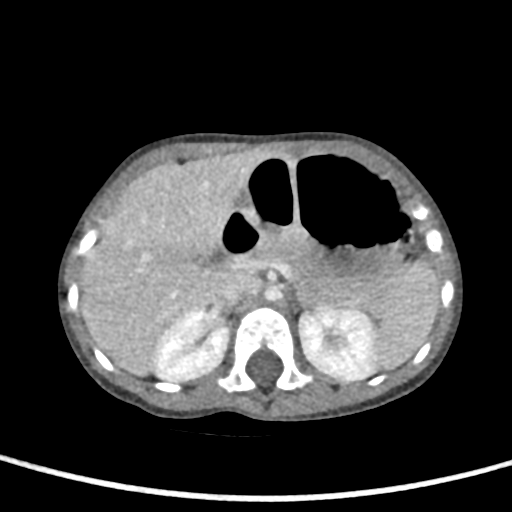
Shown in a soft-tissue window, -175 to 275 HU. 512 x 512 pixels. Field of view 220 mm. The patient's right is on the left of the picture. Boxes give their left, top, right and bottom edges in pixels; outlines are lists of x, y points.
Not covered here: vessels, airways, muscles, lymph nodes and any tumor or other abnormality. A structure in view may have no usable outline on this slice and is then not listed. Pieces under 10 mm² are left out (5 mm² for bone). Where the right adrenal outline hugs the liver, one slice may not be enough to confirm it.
Pediatric CT, axial slice, girl aged 2, contrast given.
Structures:
[{"structure": "liver", "location": ["outline (264, 150) (279, 150) (284, 156) (265, 157) (256, 162) (218, 233) (219, 243) (233, 267) (261, 279) (259, 293) (250, 296) (228, 286) (222, 292) (222, 307) (198, 306) (177, 315) (155, 342) (148, 375) (140, 376) (117, 365) (91, 338) (84, 322) (80, 297) (82, 266) (117, 199) (138, 177) (166, 165)"], "area": "area 44.4 cm²"},
{"structure": "right kidney", "location": ["outline (196, 309) (209, 310) (225, 322) (228, 337) (222, 359) (209, 373) (191, 381) (171, 382) (159, 378) (153, 369) (158, 341) (175, 320) (186, 312)"], "area": "area 7.8 cm²"},
{"structure": "duodenum", "location": ["left=221, top=210, right=262, bottom=255"], "area": "area 2.4 cm²"},
{"structure": "vertebral canal", "location": ["left=246, top=349, right=282, bottom=385"]},
{"structure": "stomach", "location": ["outline (317, 153) (341, 154) (373, 168) (394, 184) (409, 208) (414, 222) (409, 245) (396, 269) (384, 280) (315, 275) (293, 249) (262, 246) (263, 233) (246, 203) (248, 178) (265, 160)"], "area": "area 30.0 cm²"},
{"structure": "pancreas", "location": ["outline (265, 248) (294, 252) (304, 263) (307, 271) (316, 278) (374, 284) (378, 290) (377, 302) (374, 306) (365, 309) (325, 305) (315, 302) (302, 292) (294, 269) (289, 263) (281, 260) (261, 260) (253, 255) (256, 250)"], "area": "area 5.0 cm²"},
{"structure": "left kidney", "location": ["outline (317, 307) (354, 309) (371, 320) (375, 328) (377, 357) (377, 369) (373, 374) (354, 381) (343, 381) (331, 377) (311, 364) (302, 348) (298, 322) (304, 311)"], "area": "area 9.0 cm²"},
{"structure": "spleen", "location": ["outline (417, 261) (426, 263) (437, 280) (438, 306) (435, 319) (425, 339) (410, 357) (390, 369) (381, 370) (378, 331) (373, 313) (380, 303) (385, 283) (402, 268)"], "area": "area 9.3 cm²"},
{"structure": "large bowel", "location": ["left=404, top=233, right=427, bottom=262"]},
{"structure": "bone", "location": ["left=68, top=284, right=77, bottom=309", "left=77, top=230, right=96, bottom=254", "left=95, top=349, right=113, bottom=370", "left=156, top=382, right=179, bottom=392", "outline (259, 308) (269, 308) (284, 318) (291, 336) (292, 357) (295, 366) (300, 373) (311, 376) (310, 381) (293, 389) (279, 388) (276, 383) (284, 370) (282, 359) (268, 347) (267, 340) (262, 338) (260, 346) (249, 356) (244, 367) (246, 374) (254, 383) (254, 387) (248, 390) (228, 391) (218, 383) (219, 379) (224, 379) (230, 374) (234, 366) (237, 330) (242, 319)", "left=370, top=375, right=385, bottom=384", "left=412, top=206, right=428, bottom=219", "left=414, top=343, right=429, bottom=363", "left=426, top=230, right=441, bottom=251", "left=441, top=281, right=453, bottom=306"]},
{"structure": "body surface (skin)", "location": ["outline (202, 132) (348, 134) (382, 147) (415, 175) (436, 202) (449, 227) (461, 265) (463, 286) (462, 308) (455, 335) (443, 359) (424, 382) (395, 400) (351, 415) (274, 422) (234, 414) (194, 419) (159, 417) (117, 398) (92, 378) (70, 345) (58, 306) (58, 272) (68, 239) (93, 195) (129, 155) (163, 138)"]}]